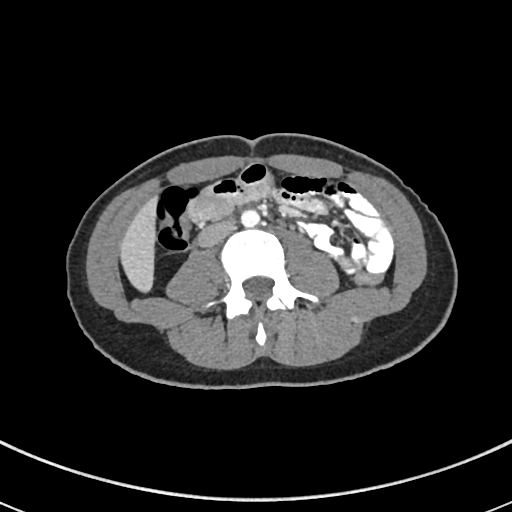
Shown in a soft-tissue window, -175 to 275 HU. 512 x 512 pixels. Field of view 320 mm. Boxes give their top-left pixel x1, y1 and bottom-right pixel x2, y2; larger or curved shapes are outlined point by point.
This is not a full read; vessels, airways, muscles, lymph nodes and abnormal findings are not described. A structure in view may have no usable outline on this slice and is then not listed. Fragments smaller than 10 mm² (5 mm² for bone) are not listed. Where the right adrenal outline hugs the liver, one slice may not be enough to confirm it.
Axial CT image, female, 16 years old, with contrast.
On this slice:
[{"structure": "liver", "location": ["x1=120 y1=196 x2=157 y2=293"], "area": "9.2 cm²"},
{"structure": "duodenum", "location": ["x1=212 y1=218 x2=220 y2=222"]},
{"structure": "small intestine", "location": ["outline [252, 162, 264, 164, 277, 186, 285, 176, 296, 174, 325, 177, 331, 181, 343, 180, 354, 186, 377, 210, 391, 232, 394, 251, 388, 269, 370, 272, 360, 268, 348, 275, 332, 253, 316, 248, 306, 230, 296, 224, 296, 221, 302, 221, 328, 225, 334, 231, 329, 242, 342, 247, 343, 253, 349, 256, 353, 237, 365, 245, 369, 239, 336, 205, 327, 215, 320, 215, 264, 197, 237, 205, 233, 212, 221, 217, 194, 223, 187, 212, 189, 201, 209, 184, 225, 177, 235, 178]"], "area": "35.3 cm²"},
{"structure": "large intestine", "location": ["x1=155 y1=184 x2=199 y2=253", "x1=354 y1=270 x2=384 y2=285"], "area": "10.3 cm²"},
{"structure": "bones", "location": ["outline [242, 231, 259, 231, 274, 235, 283, 250, 284, 269, 289, 283, 297, 290, 315, 296, 317, 301, 298, 296, 291, 308, 286, 306, 284, 309, 270, 309, 266, 303, 273, 295, 274, 280, 268, 276, 253, 275, 241, 284, 244, 297, 251, 302, 247, 313, 229, 318, 223, 299, 230, 290, 231, 280, 223, 266, 221, 256, 230, 237]", "x1=256 y1=323 x2=265 y2=345"]},
{"structure": "skin surface", "location": ["outline [281, 132, 317, 136, 356, 150, 388, 168, 426, 204, 445, 231, 457, 268, 455, 301, 444, 326, 423, 348, 403, 361, 361, 377, 323, 385, 194, 389, 151, 381, 112, 362, 92, 344, 79, 326, 67, 294, 67, 251, 85, 212, 113, 183, 169, 148, 210, 136, 257, 137]"]}]